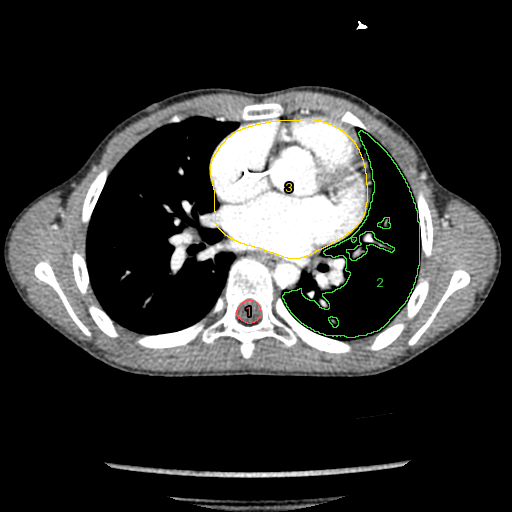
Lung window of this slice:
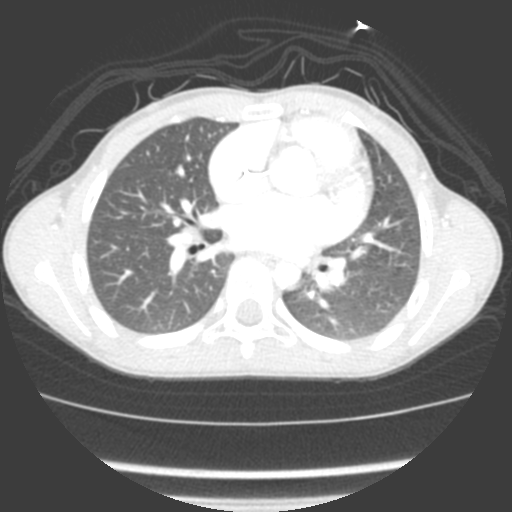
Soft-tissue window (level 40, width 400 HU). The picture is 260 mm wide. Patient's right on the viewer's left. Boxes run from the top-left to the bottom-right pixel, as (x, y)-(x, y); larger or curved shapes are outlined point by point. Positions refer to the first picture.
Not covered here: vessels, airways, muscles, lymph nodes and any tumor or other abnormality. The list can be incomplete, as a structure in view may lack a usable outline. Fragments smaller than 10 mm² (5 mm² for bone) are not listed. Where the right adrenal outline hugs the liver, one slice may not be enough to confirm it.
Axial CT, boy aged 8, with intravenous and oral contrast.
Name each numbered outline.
1: vertebral canal
2: left lung
3: heart
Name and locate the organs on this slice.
| Structure | Location |
|---|---|
| Vertebral canal | (236, 299)-(261, 323) |
| Right lung | outline (196, 117) (233, 122) (236, 127) (217, 142) (207, 163) (207, 176) (216, 207) (211, 210) (206, 207) (200, 212) (194, 207) (194, 200) (191, 202) (183, 198) (179, 201) (183, 211) (179, 216) (167, 203) (161, 204) (171, 215) (173, 225) (180, 228) (166, 239) (172, 247) (168, 274) (175, 277) (187, 260) (193, 259) (197, 263) (210, 260) (216, 266) (219, 254) (230, 254) (233, 258) (219, 294) (198, 320) (174, 331) (135, 331) (107, 312) (92, 286) (86, 251) (92, 214) (108, 178) (137, 144) (164, 126) with a hole (126, 269) (132, 272) (119, 283) (119, 276) with a hole (152, 292) (152, 301) (143, 310) (140, 306); (201, 230)-(221, 243) |
| Left lung | outline (360, 130) (387, 152) (409, 187) (419, 222) (419, 265) (407, 300) (379, 330) (355, 337) (325, 335) (301, 323) (290, 312) (282, 295) (301, 288) (306, 298) (327, 309) (329, 304) (322, 293) (342, 286) (350, 274) (345, 270) (346, 259) (342, 255) (332, 257) (323, 251) (349, 238) (368, 214) (374, 182) (370, 162) (358, 134) with a hole (366, 231) (371, 231) (376, 239) (394, 249) (391, 252) (369, 244) (364, 254) (352, 260) (346, 250) (360, 245) (359, 236) |
| Heart | outline (300, 119) (331, 124) (354, 141) (365, 167) (367, 202) (361, 221) (346, 235) (304, 257) (287, 258) (240, 243) (217, 227) (210, 163) (220, 145) (237, 130) (270, 121) |
| Esophagus | (263, 255)-(278, 266) |
| Bone | outline (40, 262) (46, 262) (50, 266) (55, 279) (69, 305) (76, 317) (87, 329) (89, 335) (85, 334) (73, 320) (59, 294) (54, 288) (36, 276) (34, 270); (72, 254)-(88, 292); outline (103, 172) (105, 173) (105, 180) (103, 186) (89, 217) (87, 219) (84, 219) (82, 216) (82, 210) (86, 194) (96, 178); outline (93, 307) (102, 311) (109, 318) (116, 334) (114, 336) (109, 336) (106, 334) (95, 322) (90, 312) (90, 309); outline (189, 328) (193, 330) (197, 328) (201, 329) (194, 337) (184, 345) (165, 348) (153, 348) (145, 346) (140, 342) (148, 336) (169, 334); outline (245, 258) (259, 262) (272, 274) (270, 277) (271, 313) (291, 331) (296, 340) (291, 345) (287, 345) (272, 335) (252, 338) (248, 342) (253, 344) (253, 349) (247, 358) (240, 349) (244, 342) (233, 336) (220, 335) (209, 343) (203, 339) (204, 331) (225, 315) (228, 305) (226, 291) (230, 272) (238, 261) with a hole (246, 298) (256, 300) (263, 312) (261, 322) (251, 327) (239, 324) (234, 318) (238, 304); (243, 103)-(281, 120); outline (279, 299) (288, 313) (299, 324) (320, 336) (336, 340) (345, 344) (347, 346) (347, 350) (338, 353) (327, 352) (319, 350) (307, 343) (292, 328) (292, 326) (278, 313) (276, 309) (276, 303); (345, 114)-(360, 125); outline (396, 324) (401, 324) (402, 326) (402, 329) (398, 336) (385, 347) (376, 350) (373, 349) (372, 346) (377, 337) (382, 332); outline (423, 282) (425, 282) (428, 285) (428, 290) (425, 299) (418, 311) (413, 316) (410, 316) (408, 314) (408, 302) (414, 290); outline (457, 270) (463, 270) (466, 272) (470, 279) (469, 282) (462, 288) (455, 290) (447, 297) (424, 332) (415, 343) (410, 344) (409, 341) (411, 338) (425, 324) (438, 305) (448, 288) (453, 273); (418, 196)-(433, 254) |
| Body surface (skin) | outline (307, 85) (348, 92) (387, 115) (414, 141) (436, 178) (476, 207) (491, 224) (500, 249) (497, 275) (479, 309) (458, 329) (402, 365) (373, 375) (166, 377) (123, 371) (96, 359) (51, 327) (25, 303) (1, 256) (1, 247) (10, 226) (29, 203) (72, 175) (118, 124) (151, 104) (191, 90) (224, 88) (264, 92) |